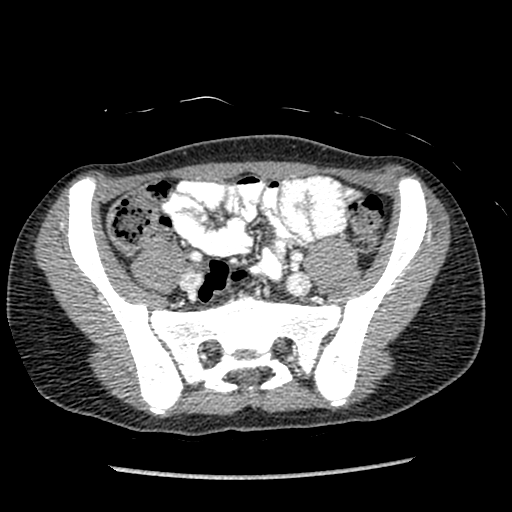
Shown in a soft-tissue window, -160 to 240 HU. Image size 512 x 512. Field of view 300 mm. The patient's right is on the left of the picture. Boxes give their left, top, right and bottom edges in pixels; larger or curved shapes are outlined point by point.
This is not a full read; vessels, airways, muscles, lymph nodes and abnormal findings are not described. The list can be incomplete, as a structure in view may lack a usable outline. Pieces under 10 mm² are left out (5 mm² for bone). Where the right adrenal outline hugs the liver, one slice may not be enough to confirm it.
Pediatric CT, axial slice, male, 14 years old.
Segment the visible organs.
Large bowel at outline (161, 178) (171, 182) (173, 185) (171, 192) (154, 213) (150, 226) (144, 230) (143, 242) (139, 249) (129, 256) (120, 254) (110, 241) (105, 228) (105, 219) (110, 207) (129, 190); outline (209, 257) (217, 258) (227, 262) (232, 266) (243, 268) (247, 271) (248, 275) (246, 279) (237, 286) (211, 302) (203, 304) (198, 301) (196, 292) (204, 278) (206, 272) (206, 263); left=348, top=192, right=385, bottom=253. Small bowel: outline (247, 174) (258, 176) (265, 182) (323, 174) (363, 194) (346, 204) (347, 224) (342, 233) (286, 248) (282, 278) (278, 281) (253, 274) (249, 269) (260, 260) (264, 245) (276, 232) (260, 210) (246, 227) (253, 244) (250, 252) (243, 256) (208, 254) (177, 234) (168, 241) (146, 244) (147, 230) (154, 224) (178, 182) (206, 180) (225, 184). Bone at outline (86, 178) (92, 179) (95, 185) (91, 197) (91, 222) (97, 252) (108, 281) (128, 303) (144, 304) (149, 318) (155, 310) (204, 311) (250, 298) (265, 303) (336, 306) (340, 309) (337, 322) (340, 324) (347, 302) (369, 291) (386, 268) (399, 224) (399, 184) (402, 180) (409, 178) (419, 183) (425, 203) (426, 227) (418, 249) (401, 275) (395, 278) (400, 280) (392, 283) (394, 286) (384, 294) (369, 320) (358, 356) (354, 386) (341, 405) (332, 405) (333, 401) (321, 393) (315, 379) (324, 348) (339, 329) (336, 326) (321, 338) (307, 373) (300, 364) (298, 352) (294, 352) (298, 349) (294, 340) (285, 335) (278, 336) (266, 352) (271, 360) (277, 360) (287, 368) (291, 379) (269, 389) (261, 386) (276, 374) (268, 365) (229, 370) (221, 380) (237, 387) (221, 392) (207, 388) (204, 379) (189, 382) (170, 353) (168, 355) (182, 387) (173, 404) (160, 414) (150, 409) (141, 394) (136, 364) (123, 328) (112, 310) (108, 309) (109, 304) (104, 303) (106, 299) (100, 299) (102, 293) (83, 274) (71, 254) (67, 236) (69, 191) (74, 184) with a hole (154, 333) (168, 345) (172, 350) (170, 353) (160, 345) with a hole (205, 339) (216, 339) (225, 352) (222, 360) (207, 370) (201, 368) (196, 353) (199, 343). Body surface (skin) at outline (255, 134) (291, 135) (358, 154) (407, 158) (424, 167) (447, 188) (473, 236) (485, 294) (483, 336) (467, 370) (436, 394) (390, 417) (308, 429) (227, 431) (196, 436) (144, 433) (72, 413) (48, 400) (37, 388) (22, 359) (6, 307) (12, 251) (20, 230) (35, 207) (62, 177) (81, 166) (127, 162) (195, 142).